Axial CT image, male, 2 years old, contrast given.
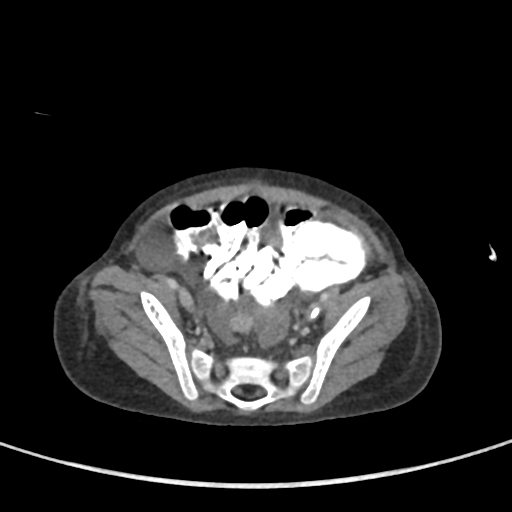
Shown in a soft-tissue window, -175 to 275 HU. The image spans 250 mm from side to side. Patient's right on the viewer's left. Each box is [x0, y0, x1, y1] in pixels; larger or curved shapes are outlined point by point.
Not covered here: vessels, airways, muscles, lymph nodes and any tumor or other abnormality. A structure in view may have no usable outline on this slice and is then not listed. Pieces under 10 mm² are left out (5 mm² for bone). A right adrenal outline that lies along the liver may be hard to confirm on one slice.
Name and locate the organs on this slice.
Small intestine: outline 252,193 264,196 271,207 269,224 261,237 263,241 275,245 280,243 276,205 280,200 288,200 313,209 317,213 316,220 334,222 355,232 366,254 362,272 351,281 318,291 308,292 293,286 270,306 256,303 240,285 239,299 228,302 221,298 202,278 207,260 204,256 192,252 185,262 176,256 167,213 178,203 193,207 216,206
Large intestine: [230, 313, 253, 334]
Bones: outline 142,292 151,294 162,305 183,337 185,344 185,358 191,380 197,393 193,399 190,399 185,395 168,347 144,310 141,300; outline 194,350 201,351 211,357 208,376 214,384 226,382 230,378 232,373 230,363 237,358 253,358 274,362 276,366 267,374 267,380 271,385 281,390 284,390 291,382 290,371 286,366 289,362 308,357 311,364 307,377 295,388 293,395 287,398 281,397 253,409 241,408 231,401 204,389 202,380 192,366 with a hole 241,381 260,383 268,394 252,402 239,400 229,390; outline 366,296 369,297 369,303 365,313 335,351 315,399 311,402 305,403 302,400 302,395 310,384 313,375 317,359 317,347 320,341 358,300
Skin surface: outline 238,166 279,168 320,178 366,202 389,225 429,289 441,325 437,363 425,386 414,397 390,409 355,417 299,425 232,427 127,411 93,399 70,381 58,360 52,332 54,307 64,287 103,252 122,223 147,198 185,178